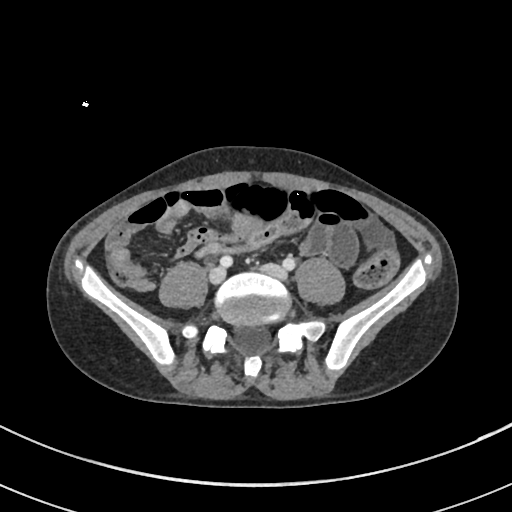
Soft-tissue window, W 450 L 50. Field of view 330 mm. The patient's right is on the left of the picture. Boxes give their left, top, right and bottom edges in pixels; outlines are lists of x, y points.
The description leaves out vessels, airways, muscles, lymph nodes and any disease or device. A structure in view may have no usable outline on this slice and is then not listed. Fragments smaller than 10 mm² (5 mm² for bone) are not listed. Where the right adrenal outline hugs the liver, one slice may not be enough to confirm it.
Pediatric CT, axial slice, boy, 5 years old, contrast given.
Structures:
Small intestine: outline (241, 181) (248, 183) (232, 198) (230, 206) (237, 213) (257, 218) (263, 223) (260, 229) (243, 241) (198, 244) (191, 252) (171, 262) (177, 248) (187, 241) (189, 230) (208, 226) (219, 232) (231, 232) (227, 220) (210, 219) (192, 208) (176, 220) (171, 235) (159, 232) (153, 223) (129, 235) (125, 247) (130, 252) (130, 259) (146, 268) (145, 278) (156, 285) (153, 290) (135, 290) (130, 286) (133, 277) (129, 270) (107, 267) (106, 235) (118, 221) (140, 205) (171, 190) (215, 188); outline (323, 188) (341, 190) (369, 209) (393, 232) (397, 248) (379, 245) (368, 251) (361, 233) (356, 228) (354, 231) (359, 241) (359, 252) (350, 266) (340, 267) (329, 257) (321, 254) (302, 255) (299, 245) (317, 214) (310, 192); 45.7 cm²
Large intestine: outline (111, 269) (118, 269) (128, 272) (131, 277) (130, 283) (125, 287) (116, 284) (109, 275) (109, 271); outline (251, 184) (276, 186) (284, 191) (295, 189) (305, 192) (315, 210) (309, 225) (256, 249) (211, 253) (196, 257) (195, 252) (204, 245) (211, 243) (241, 245) (264, 227) (265, 223) (262, 219) (240, 213) (232, 206) (234, 198); outline (379, 248) (389, 248) (393, 250) (399, 257) (399, 267) (395, 274) (383, 285) (369, 289) (361, 288) (355, 284) (353, 275) (359, 266); 23.0 cm²
Bones: outline (87, 267) (127, 306) (165, 330) (173, 352) (173, 359) (170, 363) (160, 363) (157, 361) (142, 339) (121, 316) (85, 291) (82, 287) (82, 278); left=183, top=326, right=196, bottom=337; outline (213, 325) (222, 328) (226, 333) (225, 341) (223, 344) (224, 351) (222, 352) (212, 353) (209, 350) (205, 350) (203, 347) (206, 333) (208, 329); outline (246, 273) (263, 274) (277, 280) (285, 288) (287, 293) (286, 295) (271, 296) (250, 293) (242, 296) (232, 296) (226, 298) (220, 304) (217, 303) (217, 293) (223, 284) (234, 276); outline (255, 356) (257, 356) (261, 361) (261, 365) (256, 375) (247, 375) (245, 372) (245, 362) (247, 359); outline (309, 322) (320, 322) (324, 326) (320, 335) (316, 339) (310, 339) (305, 335) (302, 335) (301, 347) (299, 349) (296, 349) (294, 351) (279, 350) (278, 331) (281, 328) (288, 324) (300, 324); outline (418, 260) (421, 261) (425, 272) (423, 283) (368, 327) (356, 342) (342, 367) (339, 369) (329, 368) (326, 358) (341, 323) (384, 297) (399, 283); left=424, top=255, right=431, bottom=263
Skin surface: outline (220, 146) (287, 148) (323, 158) (410, 206) (436, 227) (447, 242) (455, 263) (457, 312) (444, 346) (421, 371) (388, 391) (355, 401) (305, 407) (204, 407) (146, 401) (124, 395) (93, 380) (67, 357) (53, 333) (46, 303) (50, 261) (63, 235) (89, 211) (154, 171) (188, 154)